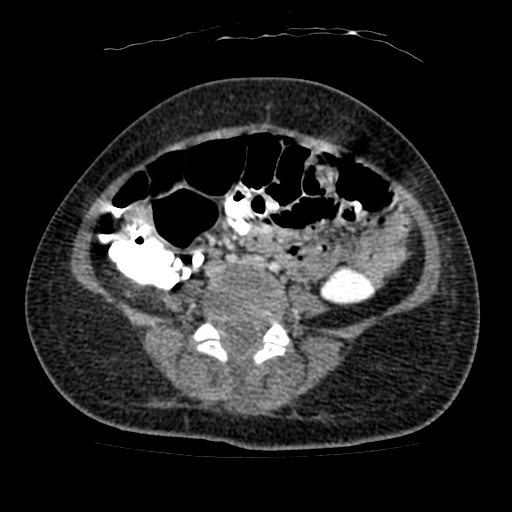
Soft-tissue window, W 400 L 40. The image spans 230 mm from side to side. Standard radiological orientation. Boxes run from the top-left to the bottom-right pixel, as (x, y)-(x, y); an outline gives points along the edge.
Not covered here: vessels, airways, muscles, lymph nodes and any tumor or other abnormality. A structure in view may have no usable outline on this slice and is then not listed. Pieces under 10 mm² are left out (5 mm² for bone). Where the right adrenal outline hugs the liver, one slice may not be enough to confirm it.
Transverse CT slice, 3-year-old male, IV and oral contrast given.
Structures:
[{"structure": "large intestine", "location": ["outline (222, 135) (242, 135) (245, 138) (245, 161) (242, 174) (229, 193) (216, 199) (220, 207) (217, 225) (185, 250) (161, 241) (188, 266) (194, 252) (203, 253) (204, 262) (194, 268) (188, 278) (170, 289) (146, 285) (126, 276) (107, 255) (108, 246) (97, 238) (100, 216) (115, 192) (131, 174) (140, 169) (144, 171) (148, 162) (162, 152)", "outline (341, 267) (352, 268) (365, 276) (373, 286) (375, 290) (374, 294) (366, 299) (350, 304) (332, 304) (325, 301) (320, 295) (321, 287) (328, 277)"], "area": "31.5 cm²"},
{"structure": "small intestine", "location": ["outline (260, 130) (289, 134) (324, 148) (345, 152) (391, 181) (411, 219) (409, 251) (395, 279) (376, 288) (364, 272) (342, 264) (312, 283) (301, 283) (271, 258) (252, 251) (229, 250) (213, 259) (202, 250) (193, 250) (188, 259) (179, 253) (186, 252) (220, 225) (220, 201) (233, 191) (246, 167) (245, 134)"], "area": "44.2 cm²"},
{"structure": "bones", "location": ["outline (205, 324) (209, 324) (212, 326) (218, 333) (219, 337) (217, 340) (226, 354) (226, 358) (224, 360) (221, 360) (214, 355) (198, 349) (197, 347) (201, 341) (196, 340) (194, 338) (194, 335) (199, 328)", "outline (274, 323) (278, 324) (285, 332) (288, 342) (282, 347) (284, 349) (282, 354) (274, 355) (257, 363) (254, 356) (263, 348) (265, 343) (263, 338)"]},
{"structure": "skin surface", "location": ["outline (258, 76) (319, 82) (345, 92) (373, 109) (397, 128) (425, 159) (461, 223) (473, 259) (479, 294) (477, 346) (467, 377) (454, 400) (435, 420) (413, 433) (350, 447) (297, 451) (251, 451) (196, 439) (133, 433) (101, 423) (77, 409) (55, 388) (36, 356) (25, 314) (28, 274) (44, 230) (75, 182) (113, 138) (162, 100) (205, 82)"]}]